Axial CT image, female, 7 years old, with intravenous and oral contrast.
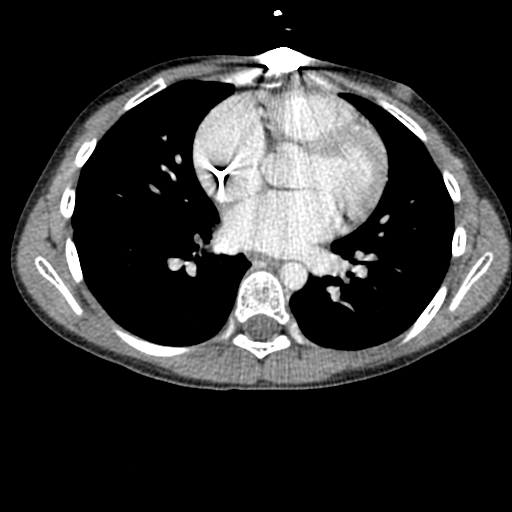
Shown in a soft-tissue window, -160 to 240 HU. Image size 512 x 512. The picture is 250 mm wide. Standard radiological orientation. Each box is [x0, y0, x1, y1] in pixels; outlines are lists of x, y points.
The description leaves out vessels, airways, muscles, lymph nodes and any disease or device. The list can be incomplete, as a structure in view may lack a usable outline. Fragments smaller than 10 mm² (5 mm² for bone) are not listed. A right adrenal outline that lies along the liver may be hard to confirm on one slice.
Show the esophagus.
At [250, 252, 279, 270].
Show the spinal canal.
Outline 260,314 269,316 275,323 275,333 271,337 255,338 250,336 246,331 246,324 248,320.
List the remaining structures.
- Right lung: outline 183,79 219,81 233,86 233,92 214,106 199,124 193,139 192,162 201,186 219,215 208,249 214,254 243,254 250,265 241,279 235,302 222,328 203,342 170,346 134,335 104,310 84,281 70,222 80,170 101,137 125,112 with a hole 173,257 192,262 196,267 194,273 189,274 182,267 170,269 168,261
- Heart: outline 274,88 316,91 342,99 374,128 385,153 385,182 367,217 325,249 306,255 272,255 240,241 206,192 194,162 196,135 202,122 215,108 238,94
- Left lung: outline 345,94 359,96 379,106 422,142 441,175 453,206 451,256 434,295 402,332 361,349 338,349 312,341 302,332 290,308 290,298 310,277 331,276 345,283 350,280 350,275 365,278 368,275 366,264 377,258 372,252 358,249 350,261 331,248 335,240 354,231 370,216 388,181 386,146 374,125 344,97 with a hole 332,284 340,288 340,303 332,301 326,291
- Skeleton: outline 39,256 43,258 51,266 62,281 80,308 81,312 79,314 73,310 58,288 39,271 35,263 36,258; [60, 189, 74, 217]; [65, 240, 81, 281]; [75, 140, 95, 166]; outline 119,332 127,334 137,340 153,344 156,346 177,348 181,351 179,353 166,356 148,354 128,343 120,335; outline 156,78 160,78 158,82 162,88 159,90 155,90 153,93 138,103 129,108 126,108 125,106 128,101 141,90 145,88 149,89 152,86 152,82; [222, 326, 229, 336]; outline 239,335 245,336 253,342 262,343 273,342 279,336 285,336 289,344 281,349 271,351 260,358 248,349 234,343 234,339; outline 265,273 275,278 281,285 283,306 288,315 285,324 278,322 272,316 263,312 255,313 244,321 240,321 235,313 238,307 238,292 243,282 252,274 262,275; [252, 69, 282, 84]; [291, 330, 299, 341]; outline 381,101 397,108 414,121 422,130 426,137 425,139 421,138 412,131 389,110 391,109 390,107 387,108 382,105 380,102; outline 442,288 445,289 445,295 443,301 434,316 418,333 406,339 414,328 418,318; [444, 172, 460, 200]; outline 484,252 491,254 491,257 494,261 493,263 489,265 486,270 470,285 457,306 451,310 450,305 462,286 466,274 476,264 480,254; [452, 227, 466, 255]
- Outer skin contour: outline 274,49 294,50 399,82 418,94 441,116 463,143 510,216 510,292 478,326 433,353 383,375 317,389 222,390 176,385 102,359 53,332 32,312 18,291 11,269 11,246 26,201 75,118 102,92 155,64 187,56 251,55